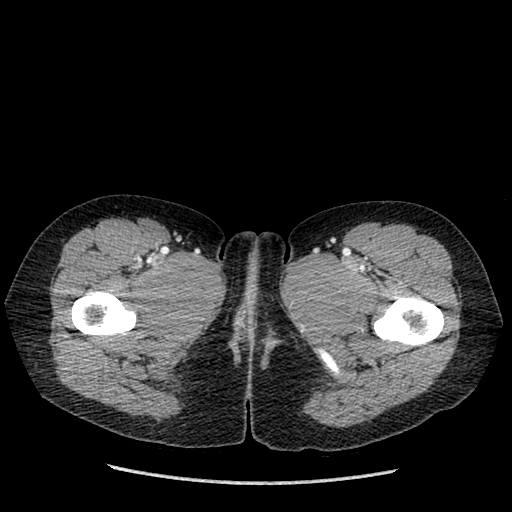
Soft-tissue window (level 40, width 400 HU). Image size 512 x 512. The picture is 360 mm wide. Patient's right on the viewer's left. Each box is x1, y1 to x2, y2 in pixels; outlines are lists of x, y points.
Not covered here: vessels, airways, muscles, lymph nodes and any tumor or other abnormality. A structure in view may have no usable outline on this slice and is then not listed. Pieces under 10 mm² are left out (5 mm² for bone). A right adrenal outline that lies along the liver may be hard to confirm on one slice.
Transverse CT slice, female aged 16, with intravenous and oral contrast.
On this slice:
Left proximal femur: outline [403, 298, 426, 302, 439, 309, 442, 315, 442, 326, 434, 338, 421, 343, 410, 343, 382, 339, 377, 334, 375, 322, 385, 315, 393, 303]; 11.7 cm²
Other bones: outline [90, 292, 108, 292, 114, 295, 127, 310, 135, 314, 134, 326, 124, 333, 111, 335, 93, 335, 84, 333, 78, 329, 72, 321, 72, 306, 76, 300]; x1=322 y1=352 x2=336 y2=371
Skin surface: outline [114, 194, 148, 196, 181, 204, 205, 215, 227, 234, 272, 232, 284, 235, 318, 212, 355, 202, 397, 200, 434, 210, 464, 235, 489, 278, 501, 315, 491, 354, 475, 386, 460, 403, 409, 431, 354, 449, 279, 451, 251, 438, 234, 445, 191, 449, 139, 441, 103, 429, 60, 409, 40, 392, 16, 344, 6, 297, 24, 256, 51, 222, 81, 203]